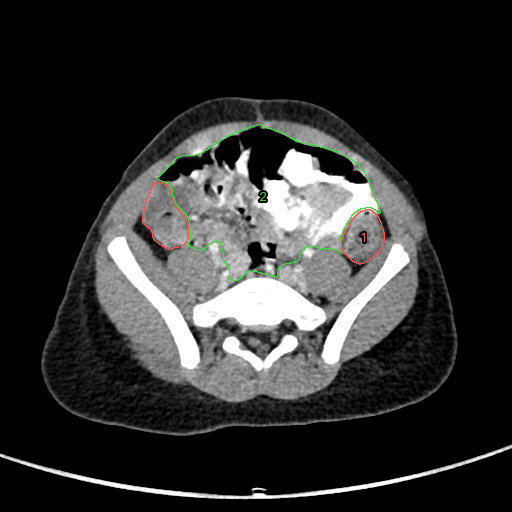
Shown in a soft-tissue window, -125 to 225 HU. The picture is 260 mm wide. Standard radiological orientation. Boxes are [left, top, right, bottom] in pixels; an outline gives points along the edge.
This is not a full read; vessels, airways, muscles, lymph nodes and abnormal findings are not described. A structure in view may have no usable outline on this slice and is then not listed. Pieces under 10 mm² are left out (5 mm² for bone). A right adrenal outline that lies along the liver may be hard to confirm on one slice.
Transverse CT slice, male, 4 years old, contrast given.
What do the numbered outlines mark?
1: large intestine
2: small intestine
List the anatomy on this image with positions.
| Structure | Location |
|---|---|
| Small intestine | outline 257,124 352,159 367,176 380,212 370,207 356,211 342,232 340,251 307,246 297,261 279,267 276,277 248,271 239,279 232,280 217,241 202,250 187,244 190,239 188,219 176,205 171,187 157,177 176,157 198,154 226,136 |
| Large intestine | outline 154,182 162,182 169,187 173,203 185,217 188,225 188,239 181,246 171,249 162,246 153,239 152,232 142,222 146,199; outline 365,209 372,210 378,216 384,232 384,242 379,251 373,257 359,264 352,261 342,251 341,240 351,219 358,212 |
| Bones | outline 117,237 125,239 129,250 145,276 181,314 195,341 199,354 199,360 194,367 188,368 182,365 174,337 161,313 120,269 108,251 108,246; outline 250,278 273,280 288,287 320,308 325,314 324,320 312,329 302,329 289,318 272,325 261,323 245,325 230,316 221,317 211,325 195,323 193,316 197,305; outline 289,335 293,336 297,341 294,348 290,351 283,353 274,360 268,367 263,367 260,369 254,367 249,361 241,356 227,351 223,346 224,341 228,337 232,336 238,341 238,347 241,350 248,351 263,361 273,350 280,345 282,340; outline 395,244 402,247 407,254 408,261 359,311 345,336 338,359 334,363 326,362 322,356 324,345 339,315 376,276 |
| Skin surface | outline 220,96 294,98 322,106 351,125 416,191 425,209 431,239 451,297 458,341 453,368 431,395 406,407 372,417 299,426 235,427 191,436 158,435 96,423 70,413 52,397 42,377 42,349 80,247 103,202 130,162 169,121 198,102 |